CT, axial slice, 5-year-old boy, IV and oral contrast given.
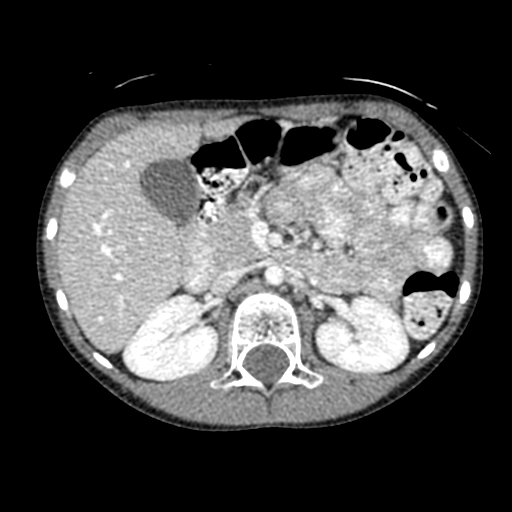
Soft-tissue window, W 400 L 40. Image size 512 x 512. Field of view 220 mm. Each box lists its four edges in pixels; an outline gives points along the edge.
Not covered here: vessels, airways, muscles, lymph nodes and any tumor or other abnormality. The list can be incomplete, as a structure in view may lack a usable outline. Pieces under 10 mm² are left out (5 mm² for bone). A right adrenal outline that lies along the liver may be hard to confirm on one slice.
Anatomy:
[{"structure": "spinal canal", "location": ["left=244, top=346, right=288, bottom=380"]},
{"structure": "liver", "location": ["outline (242, 116) (253, 117) (222, 137) (204, 140) (190, 154) (154, 159) (138, 172) (139, 193) (172, 225) (183, 254) (191, 264) (187, 274) (146, 312) (119, 350) (114, 353) (102, 351) (82, 330) (58, 268) (62, 211) (74, 181) (103, 145) (136, 128) (170, 122) (206, 124)"]},
{"structure": "gallbladder", "location": ["outline (164, 159) (175, 159) (182, 162) (193, 174) (196, 189) (196, 208) (186, 220) (177, 221) (161, 213) (144, 195) (140, 187) (139, 180) (144, 169) (150, 164)"]},
{"structure": "stomach", "location": ["outline (304, 122) (330, 122) (335, 124) (341, 131) (343, 150) (335, 156) (323, 157) (286, 173) (275, 174) (273, 171) (274, 164) (285, 129) (292, 124)"]},
{"structure": "pancreas", "location": ["left=215, top=216, right=259, bottom=266"]},
{"structure": "duodenum", "location": ["left=181, top=226, right=215, bottom=294"]},
{"structure": "small intestine", "location": ["outline (321, 160) (335, 162) (342, 180) (355, 194) (366, 198) (379, 197) (390, 207) (398, 207) (408, 200) (423, 204) (432, 225) (452, 246) (451, 265) (439, 271) (429, 267) (411, 270) (401, 280) (397, 297) (387, 301) (366, 293) (342, 295) (326, 291) (315, 286) (298, 267) (274, 258) (271, 253) (276, 248) (293, 248) (315, 254) (332, 251) (311, 222) (300, 220) (277, 227) (263, 213) (264, 197) (272, 185)"]},
{"structure": "large intestine", "location": ["outline (260, 117) (276, 119) (281, 124) (273, 156) (241, 185) (222, 220) (210, 227) (198, 226) (195, 214) (199, 207) (199, 184) (189, 163) (190, 157) (203, 144) (225, 138) (247, 122)", "outline (356, 114) (372, 114) (386, 119) (405, 131) (419, 146) (445, 185) (445, 196) (455, 211) (455, 222) (451, 227) (445, 230) (438, 228) (427, 205) (418, 199) (408, 198) (391, 205) (381, 195) (363, 195) (350, 187) (341, 172) (340, 162) (346, 151) (345, 125)", "outline (418, 270) (427, 270) (435, 275) (452, 270) (459, 276) (457, 293) (444, 322) (438, 331) (425, 341) (416, 339) (408, 333) (402, 313) (402, 285) (409, 275)"]},
{"structure": "right kidney", "location": ["outline (183, 294) (189, 294) (199, 302) (203, 320) (217, 332) (218, 348) (215, 356) (200, 370) (168, 381) (135, 375) (127, 368) (122, 357) (126, 344) (155, 306)"]},
{"structure": "left kidney", "location": ["outline (357, 297) (381, 302) (399, 318) (407, 335) (408, 351) (394, 368) (373, 373) (345, 369) (328, 362) (316, 348) (317, 324) (322, 320) (337, 319) (350, 300)"]},
{"structure": "bones", "location": ["left=46, top=218, right=57, bottom=239", "left=57, top=290, right=67, bottom=309", "left=60, top=169, right=75, bottom=187", "left=94, top=353, right=111, bottom=367", "outline (260, 293) (276, 293) (292, 308) (300, 340) (300, 361) (322, 378) (315, 386) (281, 382) (279, 380) (290, 365) (289, 358) (279, 346) (261, 342) (252, 347) (242, 361) (242, 367) (261, 386) (224, 387) (242, 378) (242, 374) (235, 367) (225, 376) (231, 368) (230, 342) (236, 311) (248, 298)", "left=418, top=343, right=434, bottom=358", "left=433, top=150, right=448, bottom=171", "left=459, top=281, right=470, bottom=303", "left=462, top=207, right=473, bottom=227"]},
{"structure": "skin surface", "location": ["outline (336, 92) (371, 92) (410, 106) (444, 137) (470, 182) (482, 223) (482, 273) (472, 314) (451, 350) (428, 376) (397, 400) (361, 418) (326, 427) (233, 431) (189, 429) (146, 415) (116, 397) (73, 358) (59, 339) (47, 314) (38, 280) (36, 234) (40, 205) (50, 176) (69, 145) (96, 116) (124, 105) (192, 98) (266, 99)"]}]